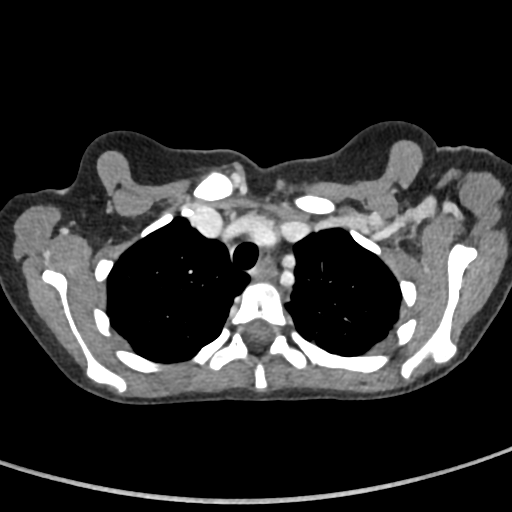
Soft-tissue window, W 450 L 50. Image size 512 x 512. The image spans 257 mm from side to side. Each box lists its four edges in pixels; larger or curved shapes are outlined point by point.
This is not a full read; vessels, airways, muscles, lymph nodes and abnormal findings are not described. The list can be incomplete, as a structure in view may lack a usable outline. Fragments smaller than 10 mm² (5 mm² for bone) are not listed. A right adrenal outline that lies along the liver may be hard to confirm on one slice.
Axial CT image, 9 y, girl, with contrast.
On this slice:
| Structure | Location |
|---|---|
| Right lung | outline (177, 218) (186, 220) (206, 240) (222, 244) (231, 268) (247, 275) (248, 281) (233, 296) (215, 338) (186, 359) (155, 361) (141, 355) (113, 325) (108, 312) (108, 277) (125, 252) |
| Spinal canal | outline (254, 318) (263, 318) (267, 320) (273, 328) (273, 340) (270, 346) (265, 351) (260, 353) (256, 353) (248, 348) (243, 337) (244, 326) |
| Esophagus | left=256, top=257, right=276, bottom=280 |
| Left lung | outline (335, 228) (346, 232) (358, 246) (370, 252) (389, 271) (399, 289) (397, 316) (387, 332) (354, 355) (329, 351) (320, 345) (319, 328) (310, 339) (306, 338) (297, 329) (287, 307) (296, 289) (298, 258) (295, 246) (311, 234) |
| Bones | outline (47, 269) (60, 273) (65, 278) (67, 305) (73, 323) (81, 339) (93, 358) (100, 365) (120, 377) (125, 382) (126, 387) (123, 391) (120, 391) (115, 386) (108, 383) (98, 382) (87, 374) (87, 360) (82, 347) (70, 327) (64, 311) (60, 293) (54, 286) (45, 282) (42, 278) (42, 274); left=94, top=309, right=109, bottom=335; left=95, top=259, right=112, bottom=281; outline (118, 351) (126, 351) (135, 354) (156, 365) (157, 369) (155, 371) (149, 372) (143, 372) (134, 369) (124, 363) (118, 357) (116, 353); outline (167, 213) (172, 216) (170, 221) (143, 236) (141, 234) (148, 226); outline (212, 173) (222, 174) (231, 182) (232, 189) (230, 194) (217, 200) (204, 200) (196, 197) (194, 195) (194, 190) (202, 181); outline (225, 328) (229, 332) (229, 335) (218, 348) (220, 350) (226, 348) (231, 343) (234, 335) (237, 333) (239, 334) (241, 340) (246, 347) (247, 352) (245, 357) (232, 359) (216, 370) (210, 367) (210, 361) (212, 358) (211, 356) (202, 364) (195, 361) (194, 358) (201, 349) (214, 341); outline (259, 283) (272, 286) (278, 293) (282, 314) (285, 320) (282, 325) (272, 324) (262, 317) (255, 317) (244, 323) (234, 323) (232, 321) (240, 308) (242, 296) (245, 290) (249, 286); left=255, top=365, right=266, bottom=388; outline (279, 335) (282, 335) (285, 338) (289, 348) (300, 352) (304, 356) (304, 367) (296, 367) (282, 353) (270, 352) (270, 348) (274, 340); outline (293, 332) (295, 332) (307, 342) (313, 344) (329, 354) (348, 358) (364, 356) (384, 356) (386, 358) (386, 361) (379, 368) (371, 372) (354, 371) (339, 367) (327, 367) (317, 363) (313, 363) (293, 339); outline (307, 195) (325, 198) (333, 204) (334, 208) (327, 213) (307, 212) (296, 204) (296, 200) (298, 198); left=350, top=230, right=380, bottom=254; left=397, top=319, right=416, bottom=344; left=400, top=281, right=416, bottom=306; outline (458, 244) (473, 248) (477, 254) (463, 271) (461, 286) (458, 290) (458, 301) (452, 314) (449, 337) (455, 346) (455, 352) (447, 360) (441, 362) (437, 362) (432, 354) (429, 353) (413, 368) (406, 378) (401, 373) (402, 366) (428, 341) (438, 328) (443, 317) (449, 295) (448, 256) (451, 250) |
| Skin surface | outline (387, 121) (413, 124) (444, 144) (488, 150) (510, 160) (511, 164) (510, 297) (470, 354) (450, 372) (424, 387) (370, 400) (120, 403) (94, 395) (72, 382) (1, 295) (1, 204) (23, 193) (66, 184) (76, 173) (87, 148) (104, 134) (135, 132) (177, 148) (225, 149) (263, 164) (274, 164) (331, 150) (369, 126) |